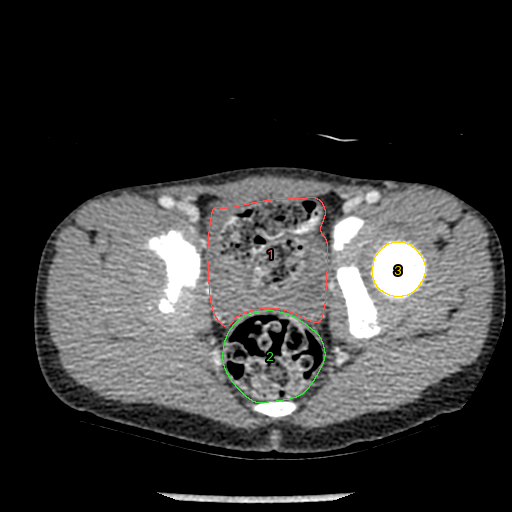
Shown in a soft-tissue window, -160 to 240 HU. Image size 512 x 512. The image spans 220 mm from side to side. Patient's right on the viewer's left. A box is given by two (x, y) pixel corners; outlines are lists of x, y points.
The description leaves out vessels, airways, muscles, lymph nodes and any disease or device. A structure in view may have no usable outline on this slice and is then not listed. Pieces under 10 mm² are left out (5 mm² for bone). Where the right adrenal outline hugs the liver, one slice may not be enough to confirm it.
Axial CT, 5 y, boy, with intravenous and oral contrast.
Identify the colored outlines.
1: large bowel
2: rectum
3: head of the left femur
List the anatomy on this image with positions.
| Label | Position |
|---|---|
| Large bowel | outline (306, 197) (319, 199) (325, 209) (320, 227) (327, 242) (325, 303) (321, 319) (313, 322) (283, 309) (260, 308) (244, 312) (229, 325) (222, 325) (213, 313) (209, 295) (207, 246) (212, 209) |
| Rectum | outline (266, 310) (294, 316) (314, 330) (321, 338) (325, 356) (314, 380) (302, 394) (289, 399) (255, 402) (229, 378) (222, 352) (226, 335) (238, 319) |
| Head of the left femur | (372, 241)-(425, 296) |
| Remaining bones | outline (171, 231) (179, 233) (181, 238) (199, 254) (200, 271) (194, 284) (183, 284) (179, 289) (180, 294) (177, 299) (174, 302) (169, 302) (173, 311) (168, 310) (163, 312) (160, 310) (159, 304) (160, 300) (163, 298) (168, 299) (167, 293) (164, 290) (168, 288) (169, 283) (167, 266) (165, 260) (150, 246) (149, 242) (154, 238) (159, 239) (161, 236) (165, 237); (255, 402)-(295, 416); (334, 217)-(363, 250); outline (341, 267) (357, 268) (363, 285) (370, 298) (373, 300) (373, 306) (376, 310) (375, 324) (379, 327) (379, 330) (377, 333) (369, 337) (358, 338) (350, 331) (346, 300) (337, 278) (337, 271) |
| Body surface (skin) | outline (270, 166) (428, 184) (455, 195) (487, 219) (503, 251) (510, 279) (510, 296) (491, 354) (467, 398) (454, 410) (400, 433) (318, 453) (244, 452) (208, 447) (107, 421) (63, 402) (44, 378) (34, 337) (38, 267) (46, 242) (58, 224) (83, 202) (111, 190) |